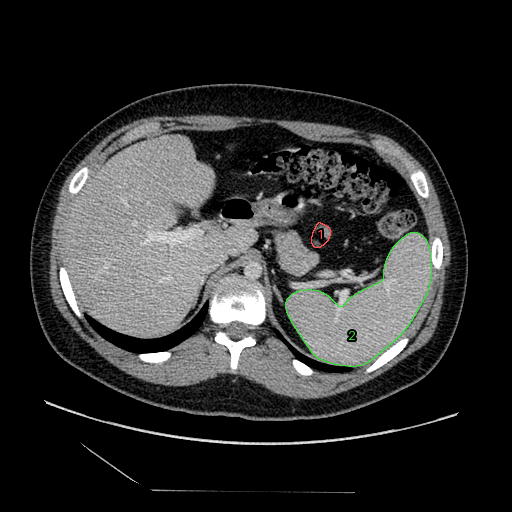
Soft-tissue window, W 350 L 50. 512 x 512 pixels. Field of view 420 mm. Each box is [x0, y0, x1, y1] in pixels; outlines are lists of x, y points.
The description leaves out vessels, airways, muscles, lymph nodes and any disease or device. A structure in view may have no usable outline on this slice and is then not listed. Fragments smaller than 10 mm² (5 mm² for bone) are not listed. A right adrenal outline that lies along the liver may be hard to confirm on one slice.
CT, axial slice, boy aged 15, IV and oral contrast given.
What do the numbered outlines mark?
1: small intestine
2: spleen
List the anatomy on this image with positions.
Liver: outline 170,134 183,134 191,140 196,159 213,170 214,183 200,207 178,207 173,224 156,230 152,239 162,245 196,240 207,234 201,227 202,220 220,230 232,225 247,226 254,228 257,234 248,246 204,280 185,317 173,331 158,337 128,335 105,325 84,307 58,255 56,239 70,203 107,160 135,144. Right lung at outline 203,308 206,309 205,316 199,326 189,336 180,342 161,351 130,351 120,347 103,337 91,325 90,321 95,321 98,324 124,336 138,338 140,340 154,340 157,338 169,336 183,328. Duodenum at [218, 196, 259, 226]. Spinal canal: [227, 320, 246, 338]. Large intestine at outline 293,142 360,152 387,166 402,179 403,192 397,201 417,214 416,224 403,235 388,239 378,231 377,217 364,212 360,202 347,195 337,198 302,179 288,183 283,174 251,178 233,176 231,171 245,168 255,157. Stomach at [254, 186, 305, 226]. Left adrenal gland at outline 272,275 277,276 277,282 283,297 283,303 278,299 272,289. Pancreas at [274, 230, 319, 276]. Spleen: outline 410,232 421,234 427,241 431,275 427,293 408,326 379,354 362,365 339,365 317,358 291,322 285,308 286,299 296,291 311,289 323,292 342,306 351,296 383,278 390,250. The left lung is at outline 297,354 300,354 310,360 314,360 320,364 335,367 336,369 318,369 299,359. Small intestine: [311, 222, 330, 247]. Bones at outline 62,268 65,270 68,276 79,315 75,312 68,302 62,289 60,281 60,271; outline 84,167 86,167 89,170 89,173 85,181 76,192 70,191 70,183 72,179 78,171; [140, 352, 169, 362]; [210, 290, 265, 324]; outline 219,333 224,334 228,339 233,342 238,342 246,337 251,337 255,341 255,343 252,346 246,346 241,350 239,353 237,365 234,369 230,364 231,354 229,349 225,345 220,344 215,340 215,337; outline 294,360 297,360 307,366 311,370 311,373 309,375 301,374 294,367; outline 403,339 407,341 403,348 396,355 379,367 368,371 368,368 383,353; [412, 171, 429, 197]; [431, 239, 442, 267]. Skin surface at outline 205,84 261,84 348,98 399,118 427,144 447,180 461,217 467,244 467,281 453,336 437,364 418,382 378,403 338,417 259,423 235,417 201,417 140,403 83,374 53,349 40,325 32,296 30,243 38,206 54,171 91,128 115,111 159,92.